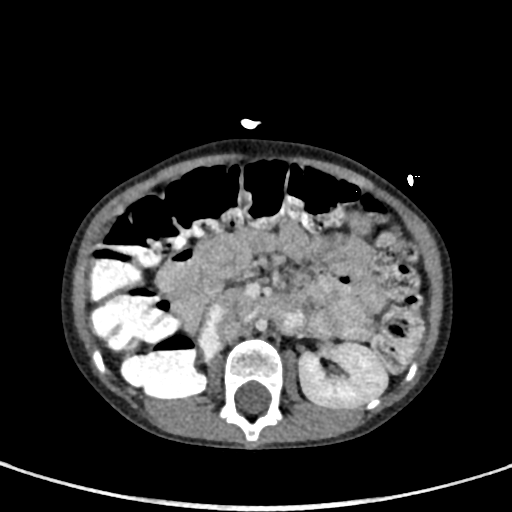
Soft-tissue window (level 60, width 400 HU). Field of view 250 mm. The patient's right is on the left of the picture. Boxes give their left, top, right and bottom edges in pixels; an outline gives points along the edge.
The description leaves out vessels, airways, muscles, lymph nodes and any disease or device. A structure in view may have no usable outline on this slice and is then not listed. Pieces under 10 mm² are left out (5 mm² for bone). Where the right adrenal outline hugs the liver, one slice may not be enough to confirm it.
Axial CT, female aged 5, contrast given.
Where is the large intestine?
Outline (256, 158) (293, 159) (323, 168) (375, 194) (392, 211) (392, 215) (387, 222) (379, 223) (352, 205) (346, 209) (340, 227) (330, 227) (321, 233) (309, 232) (300, 221) (286, 215) (269, 231) (240, 225) (227, 231) (203, 233) (174, 250) (160, 264) (152, 281) (172, 301) (171, 313) (181, 320) (181, 329) (195, 343) (195, 366) (206, 376) (206, 384) (201, 393) (180, 399) (148, 395) (120, 373) (123, 354) (104, 345) (88, 325) (87, 286) (98, 239) (124, 207) (180, 173) (199, 165); outline (400, 237) (413, 242) (418, 249) (418, 259) (413, 266) (421, 277) (417, 292) (425, 299) (421, 305) (425, 327) (421, 346) (410, 365) (402, 373) (393, 374) (370, 346) (378, 333) (381, 317) (392, 305) (380, 287) (378, 275) (370, 265) (379, 251) (388, 248).
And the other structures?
- Small intestine: outline (350, 208) (355, 208) (376, 225) (376, 236) (394, 223) (401, 228) (401, 234) (388, 246) (377, 250) (369, 261) (379, 290) (390, 302) (380, 315) (377, 330) (369, 341) (336, 336) (320, 340) (304, 334) (310, 315) (304, 307) (290, 301) (288, 293) (290, 279) (300, 266) (280, 251) (254, 254) (251, 260) (258, 268) (255, 275) (238, 281) (226, 279) (222, 290) (205, 304) (193, 336) (181, 326) (182, 318) (173, 312) (174, 300) (154, 282) (161, 266) (172, 254) (189, 244) (194, 245) (204, 235) (232, 232) (241, 227) (265, 233) (278, 232) (286, 217) (299, 223) (310, 235) (321, 235) (329, 230) (348, 234) (346, 214)
- Duodenum: outline (220, 294) (230, 301) (244, 296) (252, 300) (283, 300) (303, 309) (308, 316) (307, 322) (298, 333) (289, 336) (282, 333) (272, 319) (267, 316) (259, 316) (243, 324) (238, 319) (231, 321) (222, 330) (225, 339) (222, 346) (210, 360) (203, 361) (198, 354) (198, 333) (207, 305)
- Pancreas: left=224, top=287, right=243, bottom=299
- Spinal canal: left=235, top=381, right=270, bottom=413
- Left kidney: outline (340, 343) (365, 346) (384, 367) (388, 378) (387, 385) (372, 401) (352, 408) (328, 408) (314, 403) (303, 392) (298, 361) (304, 352) (312, 352) (329, 377) (346, 379) (350, 376) (330, 354) (331, 349)
- Bones: left=94, top=353, right=103, bottom=369; outline (248, 340) (266, 342) (275, 350) (281, 363) (281, 386) (277, 404) (280, 417) (274, 424) (263, 427) (255, 439) (248, 439) (238, 425) (228, 422) (221, 415) (226, 403) (228, 357) (236, 346) with a hole (250, 379) (262, 383) (272, 396) (267, 413) (252, 424) (236, 412) (233, 400) (236, 389); left=369, top=400, right=377, bottom=407; left=408, top=366, right=415, bottom=377
- Skin surface: outline (227, 139) (298, 142) (350, 158) (406, 194) (430, 219) (445, 243) (452, 269) (453, 314) (443, 359) (429, 382) (405, 407) (364, 435) (342, 443) (272, 448) (232, 448) (170, 441) (142, 429) (115, 410) (83, 376) (68, 350) (60, 312) (62, 274) (74, 234) (88, 212) (116, 186) (156, 163) (188, 148)